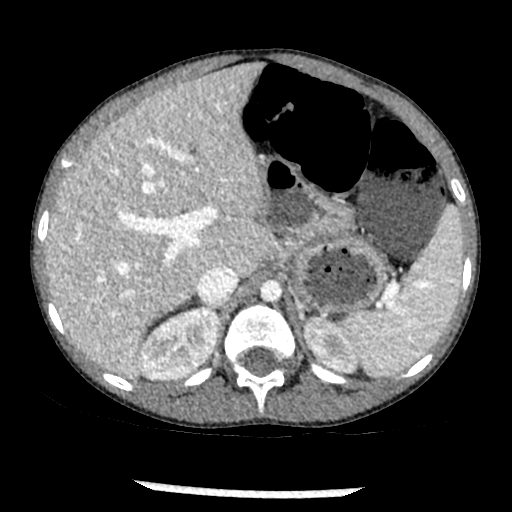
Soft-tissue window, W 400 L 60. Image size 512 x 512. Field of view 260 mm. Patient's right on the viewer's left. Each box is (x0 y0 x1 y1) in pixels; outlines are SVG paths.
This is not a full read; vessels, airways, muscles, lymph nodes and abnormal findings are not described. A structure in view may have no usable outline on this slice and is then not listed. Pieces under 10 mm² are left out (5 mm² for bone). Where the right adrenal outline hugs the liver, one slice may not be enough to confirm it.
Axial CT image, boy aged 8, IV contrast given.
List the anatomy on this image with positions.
- Liver: outline M251 62L264 63L245 94L239 124L261 174V201L255 218L272 233L274 245L246 277L226 267H213L203 272L187 301L162 313L145 330L135 359L136 376L111 371L78 346L65 328L54 303L47 246L52 211L60 187L92 142L142 101L184 82Z
- Right kidney: outline M195 308H209L218 317L217 335L210 354L196 368L181 377L169 380L144 377L138 369V357L148 335L168 318Z
- Large intestine: outline M271 62L292 66L358 91L374 117L401 120L432 153L445 181L446 199L428 239L413 259L407 262L392 256L364 229L358 219L356 188L344 196L324 191L311 184L292 162L265 143L255 142L246 135L241 124L242 107L254 81Z
- Spinal canal: (242 347 277 375)
- Stomach: outline M272 157L286 161L313 190L354 210L351 231L373 248L383 273L379 292L368 305L346 311H325L309 303L298 289L296 259L308 242L274 232L263 218L266 200L263 170Z
- Left adrenal gland: outline M288 286L291 287L297 298L310 310L303 311V320L299 318L295 301Z
- Left kidney: (303 317 356 372)
- Spleen: outline M450 203L457 209L461 234L460 283L453 310L438 336L416 359L395 373L371 377L362 368L339 322L356 311H385L392 306L402 288L403 277L427 245Z
- Bones: (37 211 48 240); (48 303 63 332); (103 373 131 390); (185 369 210 385); outline M256 305H262L278 312L287 324L294 343L293 351L288 356H282L275 348L253 345L242 350L235 358V363L258 377H264L275 370L282 373L283 383L273 385L266 392L261 410L253 390L248 385H238L235 363L226 354L224 343L236 316L241 311Z; (312 364 345 383); (403 354 431 376); (451 179 465 201); (462 259 471 289)
- Skin surface: outline M243 49L306 52L393 86L412 100L446 137L463 166L473 193L479 222V277L473 305L458 340L443 363L418 388L388 407L346 424L205 429L174 425L142 415L105 395L76 371L54 341L36 298L30 267L34 209L48 167L70 133L107 97L157 70L201 54Z